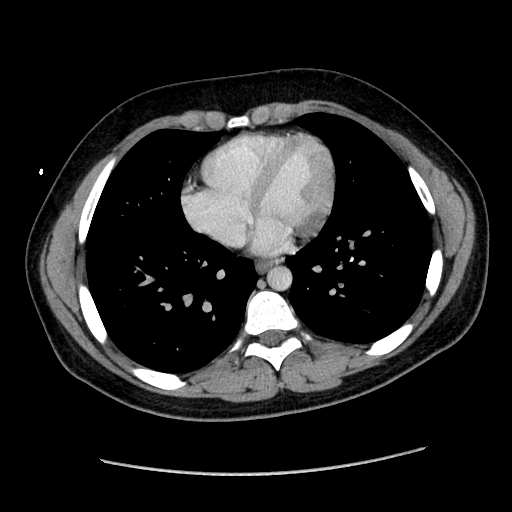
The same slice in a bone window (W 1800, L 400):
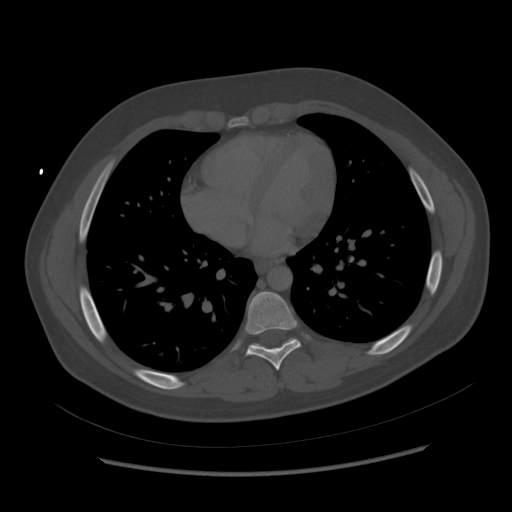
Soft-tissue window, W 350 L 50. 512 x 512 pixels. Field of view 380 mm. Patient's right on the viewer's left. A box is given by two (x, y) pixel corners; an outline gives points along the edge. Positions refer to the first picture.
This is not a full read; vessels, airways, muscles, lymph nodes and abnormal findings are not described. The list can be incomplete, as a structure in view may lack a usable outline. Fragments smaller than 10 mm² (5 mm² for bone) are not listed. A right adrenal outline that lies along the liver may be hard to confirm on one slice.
Axial CT image, 16 y, male, IV contrast given.
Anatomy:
| Organ or tissue | Where |
|---|---|
| Right lung | outline (158, 130) (218, 134) (218, 139) (185, 172) (179, 190) (179, 204) (185, 221) (194, 232) (221, 245) (235, 258) (250, 260) (257, 275) (233, 338) (204, 365) (189, 371) (162, 371) (144, 365) (115, 343) (92, 296) (86, 267) (86, 239) (108, 179) (132, 148) with a hole (198, 259) (205, 259) (208, 264) (201, 268) with a hole (133, 263) (157, 280) (137, 288) (135, 285) (143, 275) (133, 273) with a hole (221, 267) (226, 276) (217, 280) (215, 273) with a hole (190, 291) (194, 301) (185, 308) (180, 296) with a hole (205, 297) (212, 303) (212, 311) (207, 314) (201, 310) with a hole (160, 301) (170, 301) (173, 307) (166, 312); 142.2 cm² |
| Heart | outline (258, 128) (290, 128) (313, 136) (328, 147) (335, 172) (334, 197) (314, 235) (300, 249) (277, 256) (252, 255) (200, 234) (187, 221) (181, 204) (186, 181) (217, 146) (234, 134); 85.3 cm² |
| Esophagus | (255, 261)-(268, 275) |
| Spinal canal | (263, 329)-(278, 345) |
| Left lung | outline (318, 112) (356, 122) (375, 135) (399, 159) (425, 210) (429, 225) (431, 255) (419, 301) (398, 327) (373, 341) (355, 343) (326, 337) (300, 318) (290, 300) (294, 275) (286, 259) (318, 236) (332, 213) (336, 192) (336, 165) (332, 150) (321, 137) (297, 123) (301, 116) with a hole (366, 229) (372, 233) (363, 238) (361, 234) with a hole (348, 238) (356, 241) (354, 250) (347, 248) with a hole (360, 259) (366, 261) (364, 266) (356, 263) with a hole (340, 260) (344, 268) (337, 270) (335, 267) with a hole (314, 263) (322, 267) (320, 274) (310, 269) with a hole (339, 281) (345, 284) (340, 290) (347, 296) (345, 298) (327, 293); 116.4 cm² |
| Bones | outline (112, 160) (113, 164) (109, 170) (109, 173) (95, 204) (87, 232) (84, 238) (80, 240) (79, 223) (85, 203) (98, 177) (104, 168); outline (81, 288) (84, 288) (89, 293) (103, 325) (105, 335) (102, 341) (100, 341) (92, 333) (84, 317) (79, 297); (135, 369)-(183, 389); (228, 117)-(247, 127); (233, 342)-(239, 349); (246, 291)-(297, 334); outline (293, 338) (298, 340) (300, 345) (299, 347) (292, 350) (281, 361) (278, 369) (276, 369) (265, 358) (253, 354) (246, 354) (246, 350) (251, 344) (259, 344) (266, 348) (274, 348) (281, 346) (283, 343); outline (406, 325) (411, 327) (409, 333) (392, 350) (387, 353) (377, 355) (372, 355) (368, 353) (376, 342); outline (410, 168) (419, 175) (426, 185) (434, 204) (434, 210) (432, 212) (428, 210) (424, 205) (412, 181) (410, 175); (426, 251)-(442, 293) |
| Skin surface | outline (285, 68) (332, 70) (379, 88) (420, 118) (470, 170) (483, 195) (489, 226) (485, 292) (474, 321) (450, 347) (378, 389) (334, 405) (263, 419) (188, 421) (161, 417) (124, 405) (81, 381) (63, 366) (50, 344) (28, 288) (25, 266) (32, 226) (65, 162) (102, 117) (137, 94) (178, 82) |